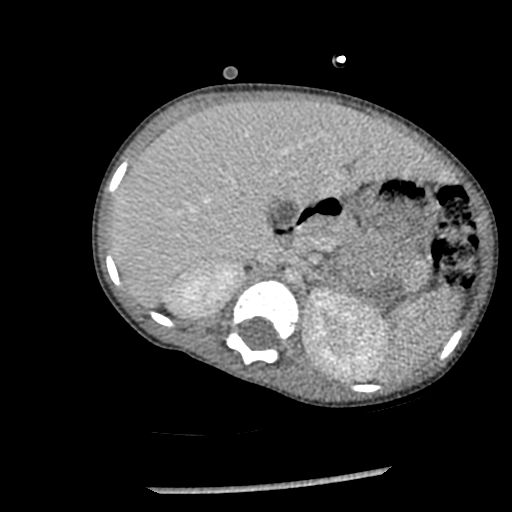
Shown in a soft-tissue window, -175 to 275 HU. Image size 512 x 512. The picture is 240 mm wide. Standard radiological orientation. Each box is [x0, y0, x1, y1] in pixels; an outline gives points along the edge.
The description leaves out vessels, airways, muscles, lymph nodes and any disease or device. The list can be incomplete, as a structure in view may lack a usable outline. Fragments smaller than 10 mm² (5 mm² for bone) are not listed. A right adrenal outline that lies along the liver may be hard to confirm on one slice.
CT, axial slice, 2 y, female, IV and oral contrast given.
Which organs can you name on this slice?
Liver, right kidney, vertebral canal, gallbladder, left kidney and spleen.
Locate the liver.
Outline 258,101 313,102 363,113 415,144 460,181 405,174 362,181 305,202 288,196 272,197 263,204 262,210 276,239 269,254 255,259 243,259 226,252 195,257 171,274 159,290 155,304 148,306 137,302 124,283 112,242 114,206 129,174 149,145 176,124 213,108; area 75.5 cm².
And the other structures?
Right kidney: outline 209,259 230,259 239,263 244,270 241,284 232,296 210,315 200,318 185,318 176,315 168,308 162,294 172,281 190,265; area 7.7 cm²
Vertebral canal: [239, 318, 277, 349]
Gallbladder: [267, 200, 299, 224]; area 1.4 cm²
Left kidney: outline 318,288 330,288 354,296 373,307 381,317 387,331 388,349 381,370 371,379 350,381 332,377 322,372 308,355 302,336 303,311 309,294; area 14.1 cm²
Spleen: outline 440,286 455,287 462,299 461,312 451,332 441,346 420,366 402,377 381,384 379,378 388,363 393,315 396,310 408,300; area 10.1 cm²
Bone: [106, 256, 119, 284]; [109, 162, 126, 191]; [151, 312, 172, 326]; outline 232,334 238,335 252,351 272,349 276,353 276,358 272,362 267,362 258,359 246,363 242,355 236,349 231,348 227,344 227,339; [234, 281, 298, 338]; [354, 384, 379, 392]; [441, 331, 461, 358]
Body surface (skin): outline 244,79 332,90 386,108 414,123 446,147 483,192 497,232 497,271 493,290 467,347 454,365 434,383 410,395 375,405 321,407 303,403 154,344 138,333 108,299 94,265 92,219 100,184 115,153 146,117 167,102 215,82 225,84